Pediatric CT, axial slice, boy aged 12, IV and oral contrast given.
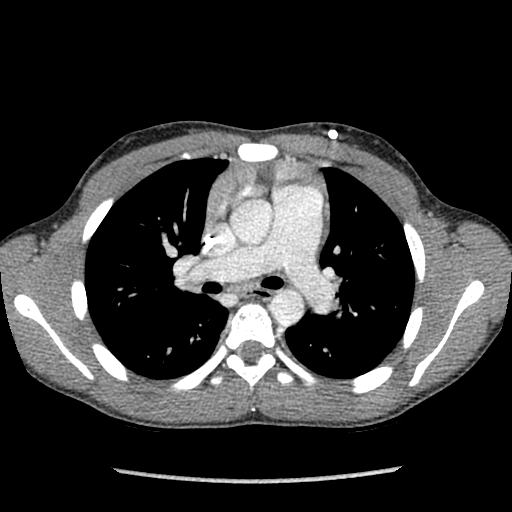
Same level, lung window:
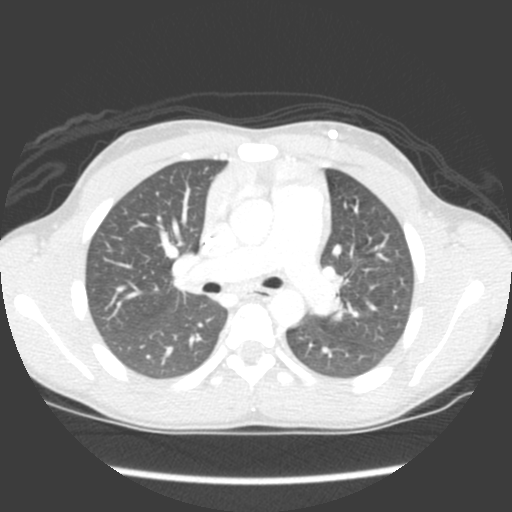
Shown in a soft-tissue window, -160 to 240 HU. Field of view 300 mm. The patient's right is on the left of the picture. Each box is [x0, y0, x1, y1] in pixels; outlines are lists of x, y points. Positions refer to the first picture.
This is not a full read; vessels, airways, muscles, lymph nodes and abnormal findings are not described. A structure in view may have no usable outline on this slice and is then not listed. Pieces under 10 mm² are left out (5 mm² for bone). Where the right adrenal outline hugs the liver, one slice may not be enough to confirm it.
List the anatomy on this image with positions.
- Spinal canal: outline 246,340 255,340 262,345 263,352 258,359 247,360 241,357 240,347 242,343
- Right lung: outline 203,159 226,163 213,177 207,190 198,250 195,253 180,251 183,242 175,220 171,222 171,231 176,240 172,240 159,224 159,245 173,261 173,286 184,296 186,293 205,295 224,308 227,316 211,352 198,366 181,375 150,377 130,368 112,352 92,318 86,292 88,248 112,207 143,180 175,162 with a hole 186,186 190,188 190,195 188,217 183,224 181,201 with a hole 132,285 140,293 128,299 125,296 134,290 with a hole 196,333 202,339 190,346 189,336 with a hole 167,345 171,345 173,350 162,364; [203, 282, 219, 292]
- Left lung: outline 327,168 354,178 389,209 403,231 413,268 411,302 401,335 374,366 350,377 324,375 311,369 293,353 286,339 286,331 299,325 306,315 330,315 334,320 340,320 345,314 354,318 359,315 348,302 345,305 340,299 340,288 348,280 331,265 320,263 332,223 330,194 324,172 with a hole 337,243 342,251 334,256 331,250 with a hole 324,346 330,349 331,357 321,351
- Heart: outline 272,182 307,184 321,191 327,199 328,231 315,259 319,272 336,283 335,291 325,305 310,305 279,268 229,281 206,278 197,270 206,224 224,209 238,190 253,183
- Thymus: outline 268,160 296,161 314,166 322,172 325,186 320,187 301,179 259,179 237,186 218,206 207,202 216,179 230,166
- Esophagus: outline 250,287 269,290 272,292 272,295 267,301 243,296 242,292
- Bones: outline 20,294 27,296 33,301 42,317 58,337 64,347 87,368 91,374 91,377 87,377 68,359 48,331 42,325 34,319 23,315 19,312 14,304 14,300; outline 76,282 80,283 83,286 86,297 86,308 81,317 77,316 72,305 72,286; outline 107,201 111,203 107,212 95,230 87,238 84,238 83,233 87,221 94,211 102,203; outline 97,345 105,348 120,363 125,375 123,379 119,379 113,376 103,367 94,352 94,347; outline 222,347 225,348 225,355 215,367 206,374 196,385 189,388 183,388 178,386 177,384 182,379 192,374 203,366; outline 249,304 260,306 266,312 271,322 273,344 268,347 257,340 246,339 237,347 231,348 226,344 232,327 231,322 238,311 243,306; outline 265,354 271,355 274,359 274,362 253,384 250,384 247,380 231,368 227,362 228,357 235,355 242,361 245,366 255,366; outline 243,144 267,144 273,146 276,150 276,153 269,159 248,161 243,159 238,151; outline 278,352 282,353 299,366 310,376 310,379 305,379 291,369 282,360; [278, 374, 291, 383]; outline 377,368 388,368 390,370 389,376 381,384 373,389 362,392 356,391 356,379; outline 407,225 415,231 423,247 425,264 423,276 421,278 418,275 412,258 410,247 406,238 404,229; outline 417,309 421,311 421,321 419,328 411,343 408,346 406,346 404,344 404,335 406,327 410,316; outline 474,281 478,281 482,284 483,292 477,300 465,307 461,311 439,351 427,365 417,382 415,384 412,384 411,381 416,367 438,346 446,335 456,307 463,293 467,287
- Skin surface: outline 184,120 250,129 334,122 384,139 409,162 436,196 482,216 510,237 510,299 491,344 462,376 405,413 374,425 345,429 267,425 223,429 143,427 109,417 41,383 30,373 20,355 1,300 1,237 57,209 90,164 121,137 142,128